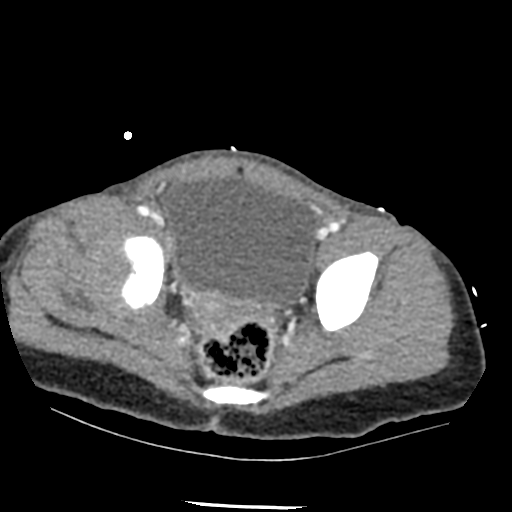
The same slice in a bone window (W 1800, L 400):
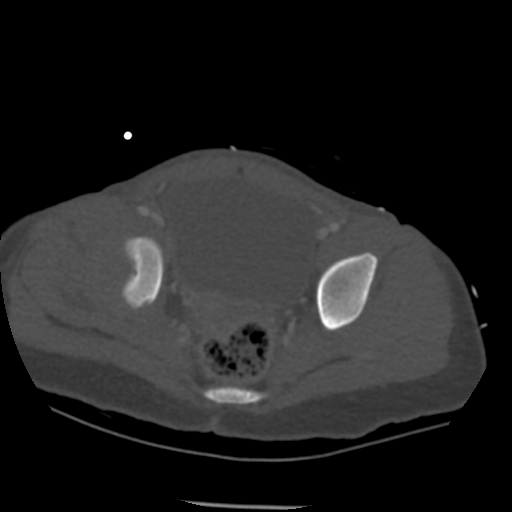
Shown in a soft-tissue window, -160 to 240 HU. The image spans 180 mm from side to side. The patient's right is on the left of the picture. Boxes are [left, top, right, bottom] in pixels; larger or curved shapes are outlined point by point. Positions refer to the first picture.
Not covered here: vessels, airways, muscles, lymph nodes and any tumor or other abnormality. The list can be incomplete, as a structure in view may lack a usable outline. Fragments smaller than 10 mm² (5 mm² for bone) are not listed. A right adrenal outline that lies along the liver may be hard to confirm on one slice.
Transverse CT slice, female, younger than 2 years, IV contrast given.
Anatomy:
- Bladder: outline 224,174 243,176 292,196 313,211 311,267 303,290 292,302 276,306 251,300 236,301 218,293 199,293 192,290 178,273 176,240 162,197 178,180
- Rectum: outline 246,315 262,316 273,328 275,344 266,372 261,378 248,384 225,383 206,375 197,364 198,343 207,334 221,330
- Uterus with cervix: [198, 298, 227, 320]
- Bone: outline 137,236 146,236 158,244 163,257 163,275 156,298 150,304 146,303 141,307 133,308 126,302 122,295 124,284 130,274 135,272 132,262 126,254 124,245 128,238; outline 226,386 252,390 266,395 256,402 239,404 227,402 218,403 211,399 208,399 203,394 206,390 210,388; outline 364,252 370,252 378,259 365,305 351,323 336,330 327,330 320,321 317,311 317,283 324,271 334,262
- Body surface (skin): outline 211,148 242,149 275,158 341,194 391,214 439,248 465,284 482,338 481,370 466,397 447,411 356,437 260,441 165,427 94,407 42,386 29,371 1,310 1,304 4,304 0,272 1,229 34,212 113,185 170,158